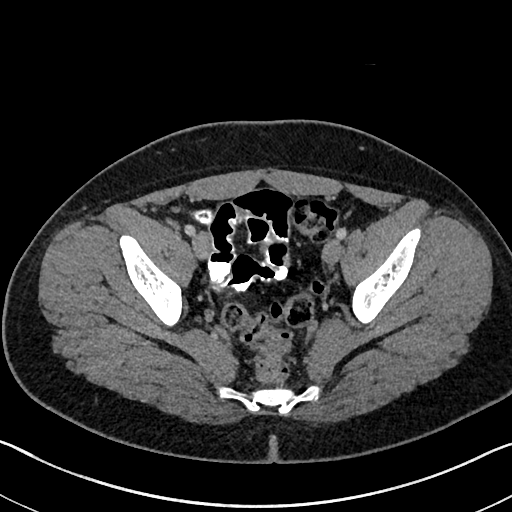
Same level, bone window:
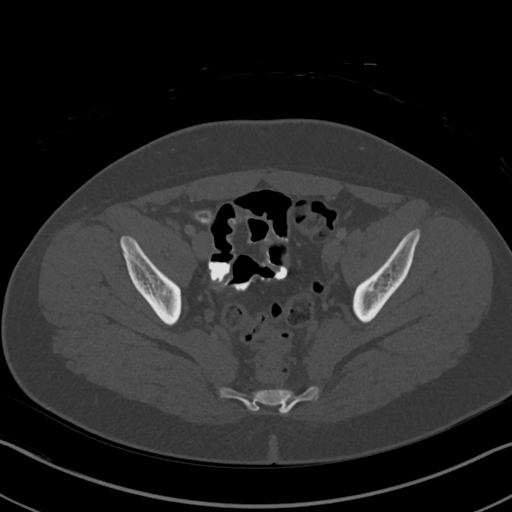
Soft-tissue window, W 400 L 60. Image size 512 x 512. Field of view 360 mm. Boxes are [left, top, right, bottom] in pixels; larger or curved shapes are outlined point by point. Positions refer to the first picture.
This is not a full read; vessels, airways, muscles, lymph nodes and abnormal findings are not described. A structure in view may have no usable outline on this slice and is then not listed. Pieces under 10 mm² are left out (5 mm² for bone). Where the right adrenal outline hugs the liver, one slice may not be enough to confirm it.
Axial CT image, 13 y, boy, with contrast.
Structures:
Small intestine: outline 259,188 279,190 291,198 291,267 282,280 256,280 241,294 219,295 211,289 207,278 212,251 208,229 214,208 219,202 with a hole 242,222 248,228 246,242 259,246 264,256 262,260 249,253 235,252 232,236 235,226; 34.8 cm²
Large intestine: outline 205,208 210,208 212,211 211,221 208,225 203,225 199,223 190,214 192,210; outline 312,278 321,280 327,287 323,296 316,295 314,298 315,314 313,319 306,326 298,329 287,326 273,327 254,351 247,349 236,335 225,329 220,321 222,308 229,302 242,304 251,316 260,311 267,313 272,300 275,299 283,305 292,295 304,292; outline 300,197 319,197 328,206 340,210 337,228 330,238 316,244 295,229 290,214 294,208 293,201; 26.2 cm²
Rectum: outline 276,328 287,328 293,332 291,349 287,355 290,374 287,380 280,385 259,383 254,377 254,357 270,332; 8.8 cm²
Bones: outline 122,236 132,237 154,265 179,287 181,291 181,311 177,321 172,325 164,323 157,316 132,283 120,246 120,238; outline 312,386 318,389 317,398 300,400 296,402 286,413 281,413 279,411 279,408 281,406 279,403 275,405 270,405 256,401 255,404 259,408 253,411 249,409 241,400 235,397 222,397 220,394 220,389 228,388 241,394 251,394 251,397 253,398 254,394 260,390 282,389 290,391 294,396 297,397 303,394; outline 415,229 419,230 420,235 406,277 375,317 368,322 362,322 354,313 352,307 356,287 389,257 408,232
Skin surface: outline 276,119 322,120 367,132 439,171 479,207 511,250 510,397 447,429 399,447 351,459 297,465 216,463 162,455 101,437 33,400 14,378 1,351 1,302 14,268 44,223 100,171 158,138 210,122